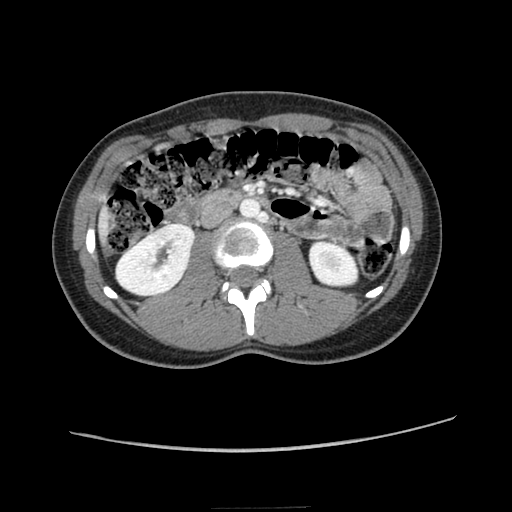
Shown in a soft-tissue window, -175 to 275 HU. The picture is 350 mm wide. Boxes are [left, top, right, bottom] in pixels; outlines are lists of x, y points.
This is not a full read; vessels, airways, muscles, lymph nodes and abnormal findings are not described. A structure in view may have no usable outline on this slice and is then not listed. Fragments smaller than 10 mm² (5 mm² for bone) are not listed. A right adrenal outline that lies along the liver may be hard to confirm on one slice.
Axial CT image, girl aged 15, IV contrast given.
Anatomy:
Liver at [97, 205, 106, 243]. Large bowel at outline 246,126 326,135 351,142 360,157 349,168 336,171 310,165 298,157 284,157 275,152 259,153 243,170 223,177 214,189 171,208 156,228 139,237 125,251 114,254 109,250 106,201 123,168 157,148 200,136 221,138; [350, 236, 393, 278]. Right kidney: outline 170,224 185,225 193,232 187,264 180,278 166,291 152,295 140,295 124,288 115,276 118,261 144,238. Small bowel: [167, 199, 199, 223]; outline 266,153 284,159 298,159 308,166 337,173 349,170 362,158 370,160 381,172 381,180 391,194 390,210 394,217 391,237 379,242 372,235 365,234 360,245 349,246 328,237 305,238 293,234 282,219 269,210 270,202 276,196 296,198 349,220 351,216 330,191 265,179 239,187 227,183 229,177 243,172 259,155. The duodenum is at outline 219,189 236,190 246,196 240,200 236,207 233,207 223,199 214,199 205,204 200,209 198,205 198,201 200,198 208,193; [255, 197, 269, 207]. The vertebral canal is at [230, 266, 258, 287]. Left kidney at [309, 242, 358, 286]. The bone is at [86, 230, 94, 251]; [104, 287, 115, 297]; outline 240,222 251,222 258,225 269,239 272,247 272,253 265,263 261,265 240,264 235,267 227,267 219,262 216,251 221,244 223,245 223,251 232,256 241,255 245,252 251,253 255,249 257,243 252,237 247,234 245,229 235,227 229,231 231,227; outline 265,280 269,284 269,291 265,299 263,301 258,302 255,307 253,332 250,334 246,330 246,323 241,310 235,304 231,303 228,300 228,293 223,289 223,286 226,283 229,288 236,288 242,293 245,298 247,298 250,292; [367, 287, 381, 297]; [400, 228, 409, 253]. The body surface (skin) is at outline 240,90 309,94 366,110 383,120 405,141 427,172 441,215 441,252 437,270 413,319 383,347 335,363 295,363 246,353 192,369 160,367 130,359 103,345 84,327 68,302 54,268 52,234 64,191 86,155 108,133 131,120 199,96.